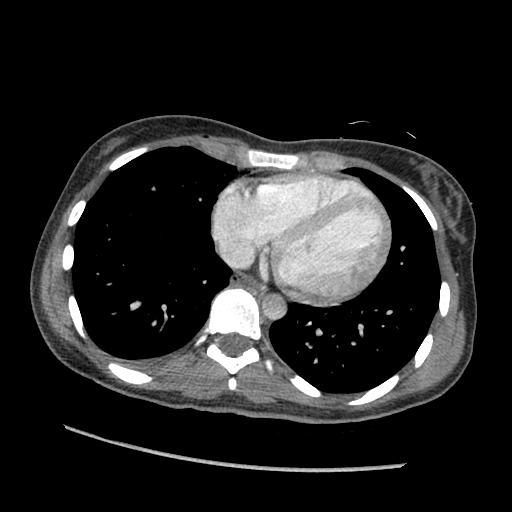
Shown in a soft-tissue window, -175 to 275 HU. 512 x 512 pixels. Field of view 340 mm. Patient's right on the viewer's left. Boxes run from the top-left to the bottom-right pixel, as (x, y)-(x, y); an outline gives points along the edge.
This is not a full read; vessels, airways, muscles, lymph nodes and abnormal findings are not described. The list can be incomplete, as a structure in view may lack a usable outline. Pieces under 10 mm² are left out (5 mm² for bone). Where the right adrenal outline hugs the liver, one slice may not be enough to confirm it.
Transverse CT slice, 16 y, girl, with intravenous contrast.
Outlined structures:
The vertebral canal is at (219, 332)-(245, 354). Right lung: outline (180, 146) (195, 148) (236, 170) (217, 195) (210, 215) (209, 232) (213, 248) (231, 271) (229, 281) (211, 299) (203, 325) (181, 347) (154, 357) (118, 357) (94, 342) (82, 319) (72, 280) (76, 226) (86, 204) (112, 172) (147, 152); area 114.6 cm². Left lung at outline (354, 168) (368, 170) (394, 184) (421, 211) (433, 238) (439, 272) (439, 298) (421, 342) (394, 373) (366, 389) (326, 391) (305, 379) (279, 355) (272, 344) (270, 328) (288, 313) (292, 305) (306, 306) (311, 312) (319, 309) (324, 317) (329, 309) (338, 306) (349, 308) (351, 313) (356, 305) (352, 301) (385, 266) (392, 247) (392, 220) (382, 200) (359, 175) (349, 171) with a hole (309, 319) (314, 322) (305, 328) (303, 325) with a hole (360, 321) (364, 324) (363, 339) (355, 328) with a hole (318, 325) (324, 331) (320, 338) (313, 333) with a hole (305, 341) (316, 344) (309, 350) (303, 344); area 71.7 cm². Heart at outline (276, 171) (328, 173) (352, 178) (365, 185) (383, 206) (391, 230) (387, 256) (373, 279) (355, 296) (328, 306) (302, 303) (289, 298) (255, 272) (230, 266) (216, 252) (211, 220) (219, 195) (244, 176); area 83.1 cm². The esophagus is at (230, 272)-(259, 287); area 1.5 cm². Right breast at outline (172, 115) (196, 118) (195, 132) (133, 145) (113, 156) (93, 172) (87, 171) (82, 166) (80, 161) (83, 154) (98, 139) (110, 131) (138, 120); area 12.2 cm². The left breast is at outline (351, 140) (406, 148) (443, 167) (459, 184) (471, 206) (475, 223) (472, 248) (463, 254) (454, 252) (450, 248) (442, 219) (424, 193) (401, 175) (353, 153) (349, 148); area 20.9 cm². The bone is at (62, 245)-(73, 269); outline (80, 201) (83, 201) (85, 203) (83, 210) (78, 219) (73, 224) (70, 225) (68, 224) (69, 215) (73, 207); outline (71, 296) (74, 298) (79, 310) (83, 335) (81, 335) (77, 330) (69, 312) (68, 301); outline (111, 363) (138, 371) (150, 377) (151, 379) (147, 382) (140, 384) (127, 382) (112, 372) (109, 368) (109, 365); outline (140, 148) (145, 148) (145, 150) (115, 169) (110, 168) (110, 165) (117, 158) (123, 154); (197, 336)-(205, 342); (206, 289)-(260, 339); outline (212, 344) (214, 344) (224, 355) (232, 358) (239, 357) (245, 351) (250, 348) (253, 348) (258, 354) (258, 359) (256, 361) (246, 364) (235, 373) (230, 373) (220, 363) (211, 358) (207, 354) (207, 350); (228, 378)-(236, 389); (248, 151)-(298, 168); (266, 361)-(271, 369); outline (296, 376) (300, 377) (314, 387) (319, 392) (319, 395) (310, 396) (298, 389) (291, 381); outline (394, 376) (397, 376) (398, 380) (395, 385) (382, 396) (362, 404) (350, 403) (351, 401) (359, 399) (370, 390); outline (404, 187) (416, 193) (425, 202) (435, 219) (437, 226) (435, 229) (431, 226) (418, 204) (405, 190); outline (428, 335) (431, 335) (432, 337) (432, 346) (422, 363) (416, 367) (415, 355) (422, 342); (439, 282)-(450, 315). The body surface (skin) is at outline (169, 114) (209, 118) (273, 140) (354, 138) (381, 142) (417, 152) (443, 167) (465, 192) (475, 221) (473, 281) (477, 313) (471, 355) (459, 378) (435, 399) (386, 417) (347, 424) (295, 423) (280, 418) (171, 409) (133, 399) (82, 377) (58, 359) (42, 337) (30, 298) (32, 264) (44, 227) (78, 161) (98, 139) (129, 122).